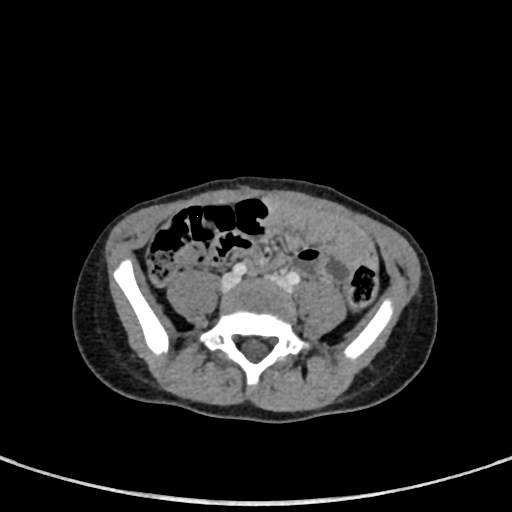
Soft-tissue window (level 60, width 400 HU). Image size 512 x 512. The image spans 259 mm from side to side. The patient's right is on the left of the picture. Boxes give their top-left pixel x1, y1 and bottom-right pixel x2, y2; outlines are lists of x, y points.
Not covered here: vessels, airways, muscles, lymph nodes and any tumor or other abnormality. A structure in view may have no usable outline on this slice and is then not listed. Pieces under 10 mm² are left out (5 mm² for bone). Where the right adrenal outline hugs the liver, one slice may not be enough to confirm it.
Axial CT image, 5 y, female, with contrast.
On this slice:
[{"structure": "large intestine", "location": ["outline [189, 204, 230, 204, 235, 215, 234, 228, 219, 233, 207, 251, 191, 256, 166, 285, 156, 287, 148, 277, 144, 260, 148, 241, 168, 217]", "outline [361, 264, 366, 264, 375, 270, 379, 280, 379, 290, 375, 299, 367, 307, 359, 311, 352, 312, 346, 304, 344, 289, 354, 270]"]},
{"structure": "small intestine", "location": ["outline [265, 196, 351, 219, 372, 239, 379, 270, 361, 262, 339, 286, 326, 278, 305, 275, 289, 264, 260, 273, 248, 255, 222, 271, 187, 267, 191, 258, 208, 252, 220, 234, 235, 230, 235, 202]"]},
{"structure": "skeleton", "location": ["outline [125, 261, 128, 261, 131, 264, 136, 284, 167, 336, 167, 348, 160, 353, 154, 352, 148, 346, 138, 317, 114, 276, 116, 270]", "outline [238, 312, 273, 316, 287, 324, 302, 343, 297, 352, 279, 357, 264, 368, 254, 383, 248, 381, 244, 369, 223, 350, 210, 348, 202, 339, 202, 336, 214, 328, 221, 318] with a hole [236, 333, 273, 335, 278, 339, 278, 342, 265, 358, 255, 364, 248, 361, 235, 347, 231, 337]", "outline [384, 302, 388, 302, 391, 307, 391, 314, 386, 324, 373, 341, 360, 354, 355, 357, 348, 356, 346, 354, 346, 349, 362, 332]"]},
{"structure": "outer skin contour", "location": ["outline [244, 176, 299, 179, 328, 186, 393, 220, 418, 243, 433, 277, 437, 327, 425, 364, 397, 394, 358, 411, 291, 423, 263, 423, 211, 417, 178, 407, 131, 399, 110, 389, 88, 368, 73, 333, 72, 303, 82, 265, 103, 229, 119, 214, 141, 202, 205, 182]"]}]